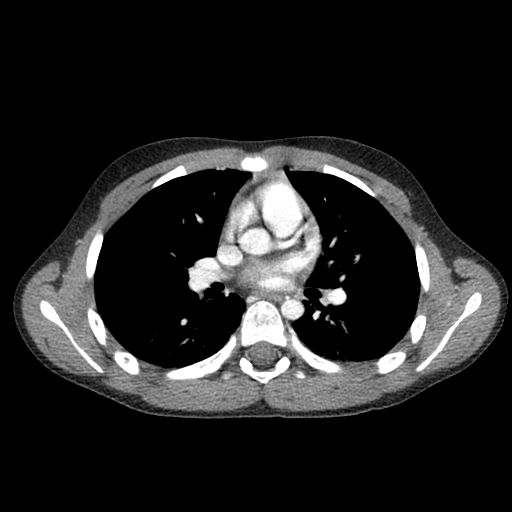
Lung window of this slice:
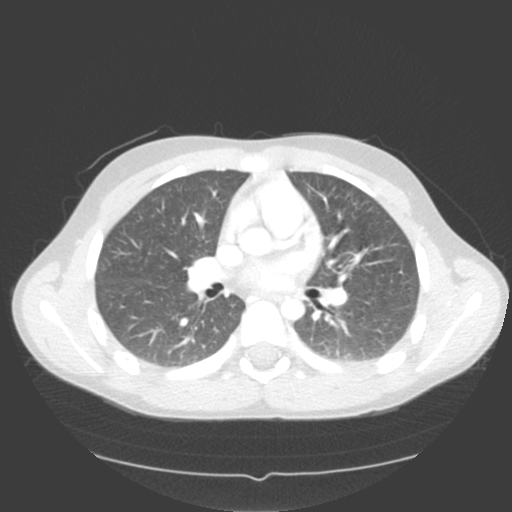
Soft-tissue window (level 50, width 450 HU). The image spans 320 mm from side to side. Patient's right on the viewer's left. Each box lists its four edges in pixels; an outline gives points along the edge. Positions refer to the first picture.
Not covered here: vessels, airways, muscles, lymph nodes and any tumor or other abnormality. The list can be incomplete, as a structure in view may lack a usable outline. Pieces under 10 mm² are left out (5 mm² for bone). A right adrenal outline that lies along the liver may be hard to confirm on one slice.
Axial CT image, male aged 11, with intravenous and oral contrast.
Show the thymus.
Outline (271, 171) (280, 171) (284, 174) (285, 177) (271, 176) (257, 181) (248, 186) (235, 199) (240, 189) (249, 180) (260, 174).
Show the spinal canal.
At left=251, top=343, right=276, bottom=367.
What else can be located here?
Right lung: outline (204, 170) (236, 170) (248, 175) (229, 201) (215, 252) (195, 259) (184, 268) (187, 271) (187, 290) (199, 302) (205, 303) (213, 299) (206, 296) (206, 291) (218, 283) (222, 286) (221, 294) (226, 298) (232, 294) (239, 297) (245, 307) (237, 326) (216, 351) (182, 365) (161, 365) (133, 353) (106, 324) (96, 302) (94, 278) (98, 259) (108, 233) (148, 193) (171, 180) with a hole (194, 212) (204, 217) (202, 226) (196, 222) with a hole (182, 317) (188, 319) (184, 326) (179, 324) with a hole (188, 335) (193, 337) (194, 341) (177, 347) (176, 345)
Left lung: outline (291, 172) (327, 174) (358, 188) (383, 208) (411, 246) (419, 281) (415, 310) (403, 334) (380, 355) (356, 358) (338, 350) (332, 355) (328, 350) (316, 351) (294, 328) (294, 323) (309, 306) (313, 309) (311, 318) (314, 321) (322, 318) (348, 333) (345, 321) (338, 317) (334, 319) (329, 309) (343, 305) (348, 299) (342, 283) (363, 253) (355, 253) (351, 263) (337, 273) (336, 286) (315, 286) (319, 296) (316, 301) (311, 301) (306, 291) (314, 287) (308, 282) (325, 253) (325, 238) (312, 208) (290, 180) with a hole (333, 235) (340, 237) (329, 249) (327, 245)
Heart: outline (269, 179) (282, 179) (293, 187) (313, 215) (320, 235) (319, 254) (309, 276) (299, 289) (291, 292) (229, 283) (217, 261) (218, 242) (232, 207) (244, 193)
Esophagus: left=255, top=291, right=282, bottom=302
Bones: outline (43, 300) (46, 301) (55, 310) (75, 343) (100, 367) (102, 370) (101, 371) (98, 371) (85, 359) (61, 327) (48, 319) (41, 312) (40, 303); outline (97, 234) (100, 234) (102, 237) (101, 246) (97, 255) (93, 272) (91, 276) (88, 277) (86, 274) (87, 254) (90, 245); outline (89, 309) (95, 312) (102, 321) (105, 330) (104, 344) (99, 342) (90, 327) (88, 321); left=114, top=352, right=138, bottom=374; outline (179, 166) (183, 166) (186, 172) (185, 174) (178, 175) (158, 185) (153, 186) (158, 179); outline (233, 336) (235, 337) (235, 345) (232, 348) (229, 355) (214, 371) (204, 374) (200, 377) (185, 379) (173, 379) (167, 375) (174, 370) (190, 366) (216, 354) (230, 341); outline (283, 357) (286, 357) (288, 359) (288, 366) (281, 373) (270, 378) (265, 383) (261, 382) (243, 371) (240, 365) (240, 360) (242, 358) (245, 358) (251, 364) (252, 369) (254, 371) (269, 372) (273, 371) (276, 368) (276, 364); left=241, top=157, right=267, bottom=171; left=241, top=301, right=286, bottom=345; outline (290, 330) (292, 330) (297, 340) (304, 348) (316, 356) (335, 364) (339, 369) (334, 372) (327, 372) (309, 364) (292, 345) (292, 333); outline (325, 165) (341, 170) (357, 178) (364, 183) (374, 194) (372, 195) (368, 193) (357, 185) (342, 177) (332, 173) (325, 172) (323, 170) (323, 167); left=377, top=351, right=405, bottom=373; left=410, top=315, right=425, bottom=342; left=416, top=246, right=429, bottom=290; outline (476, 292) (481, 295) (481, 301) (479, 306) (458, 323) (441, 350) (425, 367) (418, 370) (417, 368) (435, 350) (449, 328) (463, 313) (467, 301)
Skin surface: outline (316, 135) (354, 140) (399, 162) (420, 184) (446, 225) (502, 277) (509, 297) (500, 327) (489, 345) (467, 367) (405, 401) (354, 415) (202, 419) (152, 415) (132, 409) (59, 376) (32, 353) (14, 318) (16, 288) (25, 272) (65, 227) (95, 180) (116, 159) (145, 144) (177, 137) (269, 140)